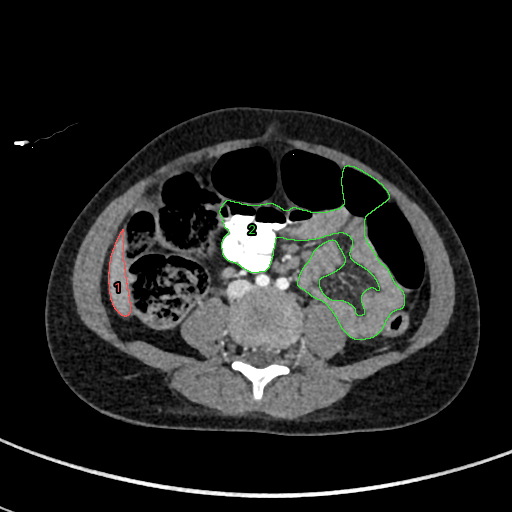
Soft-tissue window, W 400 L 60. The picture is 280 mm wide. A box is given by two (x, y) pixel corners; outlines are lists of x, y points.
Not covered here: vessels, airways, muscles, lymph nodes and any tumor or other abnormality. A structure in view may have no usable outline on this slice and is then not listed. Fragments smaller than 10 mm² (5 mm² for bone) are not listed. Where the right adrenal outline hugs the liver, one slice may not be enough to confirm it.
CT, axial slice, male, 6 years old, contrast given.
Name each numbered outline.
1: liver
2: small intestine
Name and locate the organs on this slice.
Liver: (108, 229)-(130, 316)
Large intestine: outline (251, 145) (264, 147) (273, 160) (277, 171) (274, 192) (265, 201) (257, 203) (220, 196) (222, 201) (217, 213) (221, 226) (214, 252) (208, 258) (197, 260) (209, 274) (209, 290) (174, 327) (156, 329) (144, 323) (132, 309) (125, 264) (125, 226) (130, 214) (142, 201) (156, 204) (160, 182) (176, 170) (197, 172) (212, 190) (209, 175) (216, 159) (223, 152); outline (292, 148) (325, 156) (339, 166) (341, 203) (338, 206) (324, 210) (312, 210) (296, 205) (287, 197) (280, 180) (280, 161) (283, 155); outline (390, 201) (406, 217) (425, 258) (425, 276) (421, 288) (417, 290) (408, 290) (396, 281) (367, 237) (367, 218); (382, 311)-(408, 337)
Small intestine: outline (346, 165) (376, 179) (389, 194) (385, 202) (365, 217) (364, 235) (404, 294) (403, 307) (389, 315) (376, 335) (365, 339) (350, 337) (324, 302) (297, 285) (299, 274) (313, 251) (322, 243) (335, 240) (345, 262) (336, 271) (322, 277) (319, 286) (330, 299) (348, 302) (358, 315) (364, 313) (362, 293) (370, 287) (377, 290) (379, 287) (374, 277) (350, 258) (352, 240) (345, 233) (308, 240) (277, 237) (269, 267) (259, 272) (250, 272) (227, 260) (221, 248) (228, 230) (219, 210) (226, 200) (248, 205) (273, 203) (284, 210) (292, 207) (311, 212) (337, 209) (344, 203) (341, 177)
Bones: outline (235, 361) (240, 361) (257, 369) (262, 369) (273, 364) (282, 365) (285, 366) (289, 371) (286, 374) (277, 375) (267, 382) (263, 387) (261, 397) (259, 399) (256, 399) (254, 397) (252, 381) (239, 370) (236, 370) (232, 367) (232, 364)
Skin surface: outline (230, 107) (302, 110) (352, 124) (380, 140) (399, 156) (437, 201) (463, 245) (479, 302) (479, 342) (473, 367) (460, 392) (438, 413) (408, 427) (346, 435) (154, 429) (126, 423) (96, 411) (63, 380) (48, 346) (45, 306) (54, 260) (72, 223) (108, 179) (156, 136) (194, 116)